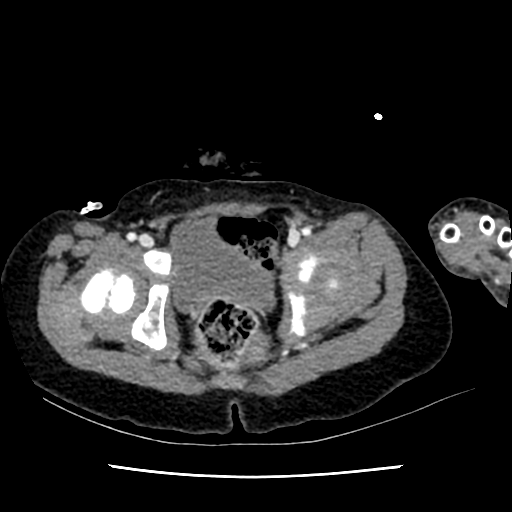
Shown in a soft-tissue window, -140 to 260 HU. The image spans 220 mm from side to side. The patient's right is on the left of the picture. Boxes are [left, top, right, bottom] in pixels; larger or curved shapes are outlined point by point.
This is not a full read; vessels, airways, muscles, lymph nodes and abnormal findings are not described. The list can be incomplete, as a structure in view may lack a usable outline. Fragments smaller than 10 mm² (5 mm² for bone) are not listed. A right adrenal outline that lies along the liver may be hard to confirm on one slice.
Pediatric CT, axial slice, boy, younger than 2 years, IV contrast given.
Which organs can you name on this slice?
Right femoral head, urinary bladder, rectum, large intestine and left femoral head.
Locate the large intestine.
Outline 267,213 277,215 284,223 277,269 274,273 241,253 216,232 216,220 220,215 256,216.
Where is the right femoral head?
Outline 105,269 117,269 121,271 128,277 132,286 133,296 130,304 127,308 118,313 110,314 92,312 86,309 80,300 82,291 88,282 95,275.
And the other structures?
Urinary bladder: outline 211,215 215,216 214,231 222,240 273,276 274,300 268,312 219,294 209,298 196,313 184,313 173,304 172,227 181,220 201,220
Rectum: outline 218,296 247,307 258,317 261,330 270,337 267,357 260,365 220,369 207,363 198,353 193,340 195,322 204,306
Left femoral head: [328, 274, 342, 290]
Other bones: outline 155,284 166,285 168,288 163,309 163,323 166,344 161,349 154,349 135,339 131,334 132,325 137,317 145,310 149,300 150,288; [143, 250, 170, 274]; [289, 293, 305, 335]; [298, 256, 316, 282]; [440, 223, 460, 242]; [479, 216, 494, 235]; [497, 227, 510, 247]
Outer skin contour: outline 188,172 211,177 265,175 361,204 380,214 422,252 430,245 430,226 434,217 446,205 462,198 485,200 510,214 510,294 498,295 468,279 447,277 443,288 451,316 451,335 441,358 430,369 370,407 341,419 313,421 269,433 229,431 217,435 184,435 104,419 61,401 34,380 22,358 1,305 4,301 1,262 34,224 53,212 73,209 82,216 101,218 115,211 131,191 156,180